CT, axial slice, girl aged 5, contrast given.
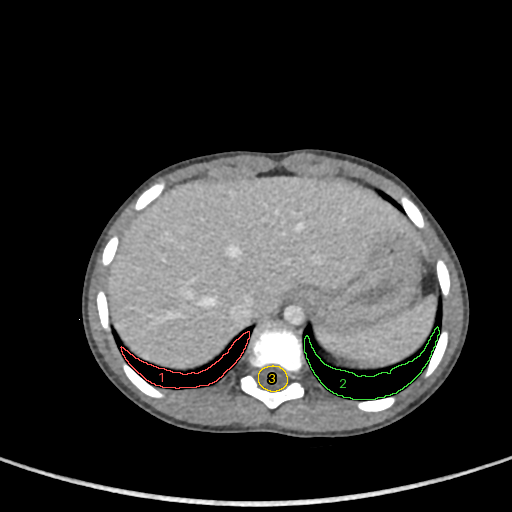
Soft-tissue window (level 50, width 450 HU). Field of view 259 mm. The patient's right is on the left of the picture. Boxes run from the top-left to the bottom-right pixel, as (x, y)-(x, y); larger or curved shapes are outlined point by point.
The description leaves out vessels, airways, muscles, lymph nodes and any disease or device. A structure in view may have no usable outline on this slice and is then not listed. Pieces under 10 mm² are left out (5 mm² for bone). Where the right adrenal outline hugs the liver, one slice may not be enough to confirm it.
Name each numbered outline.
1: right lung
2: left lung
3: spinal canal
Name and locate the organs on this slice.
Spinal canal: (258, 365)-(287, 391)
Right lung: outline (247, 331) (249, 331) (249, 338) (236, 362) (216, 381) (208, 385) (196, 387) (162, 387) (151, 383) (128, 363) (120, 347) (123, 347) (136, 358) (159, 368) (183, 374) (191, 372) (197, 373) (217, 361) (228, 351) (233, 342)
Left lung: outline (437, 326) (439, 334) (435, 346) (421, 372) (396, 393) (375, 399) (352, 399) (333, 393) (314, 374) (304, 352) (304, 338) (307, 335) (315, 353) (325, 364) (333, 368) (352, 372) (358, 376) (373, 376) (381, 372) (389, 373) (392, 368) (418, 356)
Esophagus: (291, 286)-(320, 307)
Liver: outline (282, 176) (333, 178) (367, 188) (394, 207) (418, 232) (428, 258) (406, 235) (390, 235) (379, 243) (353, 279) (328, 290) (308, 284) (296, 285) (285, 298) (237, 332) (212, 358) (200, 365) (187, 368) (162, 365) (130, 349) (117, 332) (110, 315) (108, 279) (122, 238) (131, 223) (158, 196) (185, 182)
Spleen: outline (432, 294) (437, 296) (437, 302) (426, 337) (413, 351) (396, 359) (384, 362) (350, 361) (329, 352) (316, 337) (314, 330) (316, 324) (333, 332) (363, 332) (393, 318)
Stomach: outline (393, 236) (405, 237) (420, 257) (422, 273) (414, 299) (389, 317) (358, 330) (336, 330) (317, 322) (313, 308) (324, 295) (356, 279) (382, 243)
Skeleton: (98, 293)-(107, 326); (102, 238)-(117, 263); outline (126, 366) (129, 367) (146, 383) (155, 389) (160, 394) (159, 396) (153, 397) (148, 395) (137, 387) (127, 376) (124, 370); (136, 184)-(162, 209); outline (247, 376) (251, 377) (260, 389) (268, 392) (279, 392) (284, 390) (291, 384) (297, 383) (302, 388) (303, 393) (300, 397) (283, 401) (275, 407) (269, 407) (261, 400) (247, 393) (242, 388) (242, 380); (254, 331)-(300, 370); (359, 398)-(392, 411); (402, 199)-(423, 226); (428, 333)-(447, 373); (437, 262)-(449, 293)
Outer skin contour: outline (304, 149) (340, 152) (386, 169) (415, 194) (441, 227) (461, 266) (468, 297) (467, 330) (453, 367) (442, 383) (403, 417) (373, 431) (346, 437) (308, 438) (269, 432) (198, 431) (173, 425) (152, 415) (109, 379) (94, 357) (86, 337) (82, 293) (88, 262) (100, 234) (123, 202) (142, 183) (168, 166) (221, 152)